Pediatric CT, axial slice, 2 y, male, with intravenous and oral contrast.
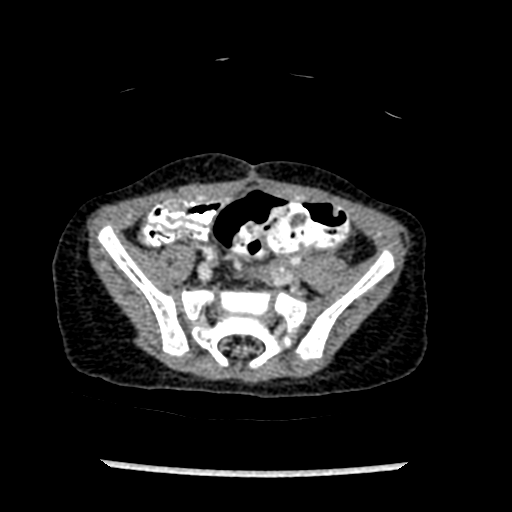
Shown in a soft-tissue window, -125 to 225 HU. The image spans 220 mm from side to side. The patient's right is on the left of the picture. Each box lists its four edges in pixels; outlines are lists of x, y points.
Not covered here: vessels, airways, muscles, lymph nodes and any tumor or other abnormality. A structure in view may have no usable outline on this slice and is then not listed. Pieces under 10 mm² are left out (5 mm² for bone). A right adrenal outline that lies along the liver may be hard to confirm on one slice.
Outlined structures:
| Structure | Location |
|---|---|
| Small intestine | outline (220, 195) (228, 197) (214, 210) (210, 217) (206, 242) (182, 239) (158, 248) (150, 248) (140, 241) (140, 230) (144, 216) (152, 206) (160, 201) (167, 198); 5.8 cm² |
| Large intestine | outline (258, 188) (285, 198) (324, 199) (337, 204) (349, 216) (346, 240) (334, 247) (283, 253) (260, 262) (248, 261) (226, 251) (210, 235) (216, 212) (230, 199); 13.8 cm² |
| Bones | outline (106, 226) (111, 228) (126, 253) (146, 278) (160, 292) (170, 296) (173, 300) (176, 319) (188, 348) (182, 354) (176, 355) (164, 351) (160, 326) (151, 304) (98, 238) (100, 232); outline (198, 290) (210, 292) (213, 295) (213, 298) (202, 304) (198, 311) (197, 317) (193, 320) (188, 317) (184, 309) (182, 293) (184, 291) (191, 292); outline (230, 317) (251, 318) (256, 320) (274, 338) (279, 350) (262, 364) (252, 367) (250, 363) (266, 350) (266, 345) (261, 339) (251, 334) (231, 333) (220, 338) (216, 344) (217, 350) (227, 361) (226, 365) (220, 364) (210, 351) (195, 339) (192, 331) (196, 326) (208, 330) (212, 329) (219, 322); left=221, top=292, right=269, bottom=314; outline (280, 293) (286, 294) (300, 302) (303, 302) (306, 307) (303, 319) (298, 325) (293, 327) (291, 331) (288, 330) (286, 318) (275, 308) (276, 299); left=284, top=338, right=289, bottom=345; outline (385, 250) (393, 259) (392, 269) (354, 298) (336, 317) (323, 344) (321, 355) (319, 357) (304, 359) (296, 350) (317, 318) (345, 295) (366, 274) |
| Skin surface | outline (205, 153) (226, 154) (249, 161) (291, 161) (316, 166) (401, 208) (417, 220) (426, 242) (428, 331) (424, 354) (412, 371) (395, 381) (360, 391) (313, 397) (259, 398) (124, 387) (89, 376) (73, 366) (60, 338) (52, 279) (56, 247) (69, 220) (82, 205) (96, 196) (124, 186) (169, 162) |